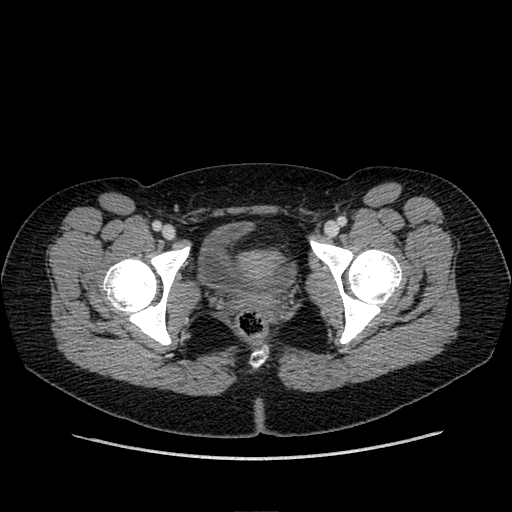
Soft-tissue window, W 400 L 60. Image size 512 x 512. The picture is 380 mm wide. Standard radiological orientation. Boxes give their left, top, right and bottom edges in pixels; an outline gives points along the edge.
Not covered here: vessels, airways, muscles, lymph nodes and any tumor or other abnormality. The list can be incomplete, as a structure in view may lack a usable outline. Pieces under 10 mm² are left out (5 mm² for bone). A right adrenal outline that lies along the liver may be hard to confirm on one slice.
Pediatric CT, axial slice, female aged 15, with intravenous and oral contrast.
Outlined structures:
[{"structure": "head of the right femur", "location": ["outline (123, 260) (142, 262) (150, 269) (155, 279) (155, 292) (152, 299) (144, 307) (127, 313) (113, 307) (104, 292) (104, 280) (107, 272) (112, 266)"]},
{"structure": "bladder", "location": ["outline (246, 219) (254, 222) (255, 230) (247, 233) (239, 241) (232, 255) (234, 267) (243, 278) (252, 281) (267, 280) (282, 266) (286, 254) (295, 257) (299, 263) (297, 278) (281, 300) (231, 297) (206, 286) (198, 278) (198, 251) (205, 234) (220, 225)"]},
{"structure": "rectum", "location": ["outline (248, 308) (259, 309) (263, 313) (268, 322) (268, 331) (266, 335) (259, 341) (248, 342) (243, 339) (237, 331) (236, 319) (242, 311)"]},
{"structure": "uterus with cervix", "location": ["outline (256, 248) (271, 248) (276, 250) (281, 255) (281, 261) (275, 270) (269, 275) (257, 278) (248, 278) (243, 275) (240, 271) (237, 264) (237, 257) (242, 252)"]},
{"structure": "head of the left femur", "location": ["outline (372, 249) (386, 252) (393, 256) (401, 269) (401, 277) (398, 285) (382, 303) (372, 303) (362, 300) (352, 290) (350, 284) (349, 271) (352, 263) (360, 254)"]},
{"structure": "remaining bones", "location": ["outline (186, 246) (189, 247) (187, 257) (174, 276) (166, 300) (164, 321) (170, 342) (164, 345) (141, 331) (138, 326) (129, 320) (129, 318) (132, 312) (140, 310) (147, 305) (155, 306) (162, 298) (163, 282) (161, 276) (151, 262) (152, 258) (161, 253) (182, 249)", "outline (265, 345) (269, 348) (267, 358) (265, 361) (262, 359) (259, 362) (261, 365) (255, 369) (248, 363) (250, 354) (252, 352) (252, 348) (261, 348)", "outline (312, 240) (318, 243) (325, 243) (347, 249) (352, 253) (352, 258) (341, 274) (343, 291) (353, 299) (359, 298) (364, 302) (375, 304) (380, 309) (363, 329) (346, 343) (340, 341) (346, 323) (343, 302) (328, 265) (314, 253) (310, 243)"]},
{"structure": "body surface (skin)", "location": ["outline (252, 162) (304, 166) (338, 176) (372, 166) (409, 168) (434, 174) (458, 187) (488, 222) (510, 268) (510, 293) (488, 358) (434, 393) (368, 423) (317, 435) (254, 435) (240, 439) (192, 437) (137, 425) (60, 391) (27, 367) (2, 297) (1, 265) (18, 230) (43, 201) (64, 188) (89, 180) (125, 177) (149, 184) (199, 168)"]}]